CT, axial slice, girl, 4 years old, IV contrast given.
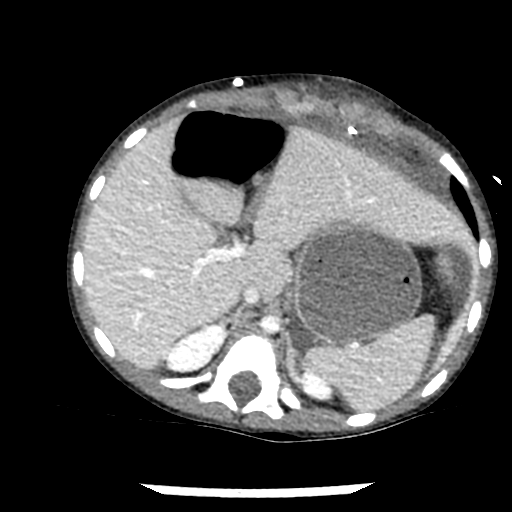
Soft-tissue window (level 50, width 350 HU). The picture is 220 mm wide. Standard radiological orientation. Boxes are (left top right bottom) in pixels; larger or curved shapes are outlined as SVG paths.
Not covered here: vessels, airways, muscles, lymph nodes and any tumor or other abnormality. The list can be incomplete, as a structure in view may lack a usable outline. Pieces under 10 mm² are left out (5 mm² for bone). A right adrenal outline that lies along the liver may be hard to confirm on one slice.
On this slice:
- Liver: outline M178 114L182 115L173 133L168 155L172 175L184 180L232 186L243 197L235 221L221 229L206 250V255L215 262L236 260L250 248L264 200L286 152L289 131L294 128L316 132L354 148L449 207L475 239L479 251V275L465 327L442 368L424 380L468 291V254L460 245L449 242L409 241L375 221L357 216L330 219L309 233L295 253L290 280L271 299L265 300L250 286L214 321L176 340L157 366L143 368L128 361L101 330L88 301L84 282L86 229L92 209L115 167L152 130Z
- Right kidney: outline M213 324L222 325L228 334L223 340L217 353L214 354L206 364L198 369L185 372L174 371L167 367L166 359L168 354L171 348L179 340Z
- Large intestine: outline M192 108L259 113L277 118L287 130L285 149L275 162L242 185L178 177L170 167V153L180 122L186 111Z; outline M441 244H451L457 246L465 255L467 264L466 288L464 293L459 297H453L445 290L434 267V250L436 246Z
- Right adrenal gland: outline M243 302H247L248 304L240 311L237 323L232 332L230 333V324L218 322L230 315Z
- Spinal canal: outline M242 371L251 372L257 378L260 385V391L244 406H239L229 391L228 382L235 374Z
- Stomach: (248 181 270 221); outline M346 217L378 224L409 247L419 269L420 299L411 317L376 337L332 342L314 334L298 315L294 301L296 265L302 243L313 231L330 220Z
- Left adrenal gland: outline M288 334L293 347L301 353V365L304 368V370L298 376L299 388L292 381L285 366L286 340Z
- Left kidney: outline M305 371L315 373L330 386L333 392V396L331 399H315L307 395L302 390L300 386V376Z
- Spleen: outline M425 313L432 316L434 325L423 368L406 393L383 407L369 411L354 409L329 382L303 364L304 354L311 347L361 348Z
- Left lung: (452 182 473 224)
- Bones: (73 252 83 285); (90 176 105 199); (94 328 114 356); (124 128 146 147); (161 372 211 388); outline M252 335L266 339L271 345L275 359V371L279 378L276 401L282 415L278 418H273L261 410L242 411L249 402L258 396L262 388L257 374L249 369L233 374L227 382L228 391L237 409L233 410L220 401H201L199 398L200 394L205 393L212 386L217 368L230 348L243 337Z; (280 388 299 408); (347 413 374 426); (422 370 446 396); (440 154 467 185); (467 302 481 331); (479 239 490 266)
- Skin surface: outline M269 73H315L347 78L380 92L427 122L442 133L463 158L491 221L497 246V277L489 313L475 349L456 379L435 402L416 416L378 431L338 439L305 440L281 435L240 434L178 417L135 393L100 363L84 341L70 308L66 262L72 220L85 182L108 146L142 114L183 90L231 76Z